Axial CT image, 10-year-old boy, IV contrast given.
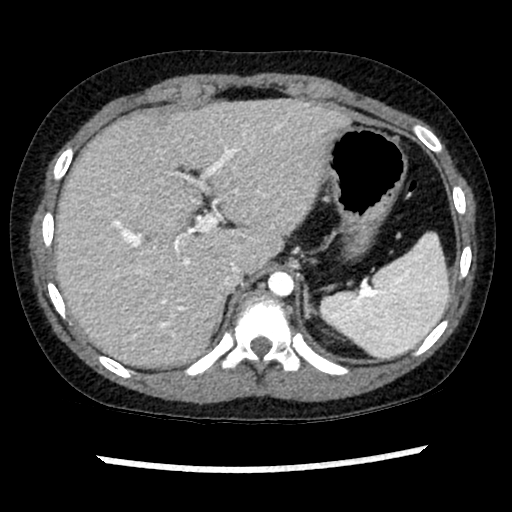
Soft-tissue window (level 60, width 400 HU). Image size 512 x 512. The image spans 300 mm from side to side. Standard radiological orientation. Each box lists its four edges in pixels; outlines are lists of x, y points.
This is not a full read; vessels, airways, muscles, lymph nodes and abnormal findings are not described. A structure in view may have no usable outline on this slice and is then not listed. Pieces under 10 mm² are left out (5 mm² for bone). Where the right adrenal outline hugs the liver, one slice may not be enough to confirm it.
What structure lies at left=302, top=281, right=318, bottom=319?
Left adrenal gland.
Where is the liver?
Outline (274, 98) (308, 100) (353, 120) (327, 143) (323, 179) (307, 217) (285, 239) (280, 253) (224, 290) (205, 349) (196, 359) (170, 369) (147, 370) (127, 365) (98, 349) (76, 321) (60, 286) (55, 264) (56, 209) (68, 173) (79, 153) (104, 128) (129, 116) (188, 110) (226, 101).
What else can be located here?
- Spinal canal: left=250, top=335, right=272, bottom=355
- Spleen: outline (427, 230) (434, 230) (439, 238) (449, 297) (437, 323) (414, 347) (392, 357) (379, 358) (321, 317) (320, 303) (330, 294) (351, 290) (363, 297) (371, 296) (375, 292) (373, 275) (409, 251)
- Stomach: outline (351, 126) (368, 126) (394, 136) (405, 150) (407, 168) (397, 198) (370, 247) (358, 260) (346, 263) (337, 254) (341, 226) (328, 180) (326, 157) (332, 140)
- Large intestine: left=402, top=176, right=419, bottom=201
- Right adrenal gland: outline (226, 291) (227, 295) (225, 299) (221, 321) (216, 332) (214, 333) (213, 331)
- Bones: left=42, top=213, right=53, bottom=245; outline (50, 283) (56, 288) (64, 303) (64, 316) (62, 316) (56, 309) (49, 295) (48, 284); outline (68, 149) (72, 152) (69, 165) (63, 175) (56, 178) (54, 174) (54, 167) (56, 162) (58, 158); outline (102, 356) (117, 362) (128, 371) (129, 376) (123, 377) (109, 370) (99, 360); outline (226, 333) (230, 335) (232, 339) (232, 345) (221, 354) (208, 368) (194, 375) (189, 374) (187, 370) (198, 360) (208, 354) (221, 341); outline (268, 300) (278, 305) (283, 312) (291, 340) (296, 334) (300, 334) (312, 351) (347, 371) (342, 374) (321, 371) (296, 350) (291, 340) (289, 347) (298, 359) (299, 365) (295, 370) (286, 370) (276, 358) (264, 359) (272, 347) (272, 342) (264, 335) (258, 335) (250, 341) (250, 349) (257, 359) (244, 357) (231, 367) (223, 367) (222, 363) (238, 345) (235, 328) (243, 313) (249, 306); outline (416, 126) (420, 126) (428, 130) (437, 139) (441, 148) (437, 151) (430, 149) (418, 137) (414, 129); outline (444, 321) (447, 323) (441, 335) (426, 350) (419, 354) (416, 354) (416, 352) (429, 334) (439, 324); left=453, top=187, right=465, bottom=213; left=460, top=247, right=471, bottom=276
- Skin surface: outline (174, 50) (324, 50) (354, 54) (386, 64) (414, 78) (438, 96) (454, 114) (475, 147) (489, 182) (495, 215) (495, 255) (487, 298) (475, 333) (457, 365) (434, 389) (400, 405) (341, 419) (309, 423) (226, 423) (138, 415) (111, 409) (81, 394) (51, 364) (26, 319) (12, 268) (10, 208) (22, 160) (46, 115) (80, 82) (125, 60)